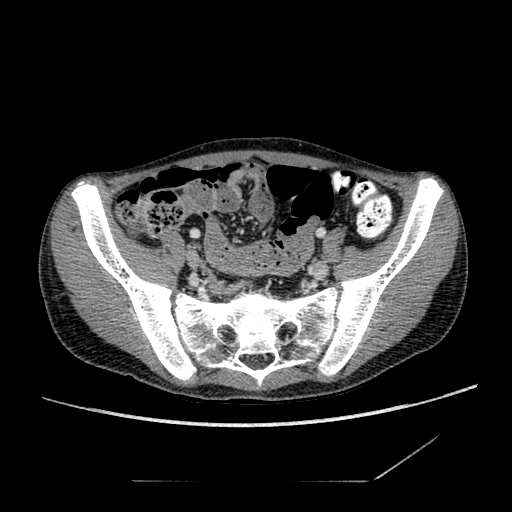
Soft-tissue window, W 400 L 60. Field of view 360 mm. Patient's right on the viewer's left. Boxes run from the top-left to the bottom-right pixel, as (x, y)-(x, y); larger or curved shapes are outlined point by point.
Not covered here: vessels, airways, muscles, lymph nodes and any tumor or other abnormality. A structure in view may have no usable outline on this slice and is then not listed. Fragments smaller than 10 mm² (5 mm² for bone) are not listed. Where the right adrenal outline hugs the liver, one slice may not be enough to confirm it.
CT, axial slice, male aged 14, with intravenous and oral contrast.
Structures:
Large intestine: outline (128, 188) (135, 188) (143, 194) (159, 189) (175, 190) (179, 193) (185, 205) (185, 220) (179, 226) (162, 233) (158, 237) (133, 235) (118, 220) (113, 207) (116, 196); outline (335, 169) (346, 169) (360, 174) (372, 180) (382, 192) (389, 196) (392, 207) (392, 220) (383, 234) (374, 239) (367, 239) (357, 232) (357, 210) (351, 199) (349, 197) (339, 198) (334, 191) (331, 173)
Small intestine: outline (240, 162) (285, 164) (329, 172) (334, 208) (315, 230) (313, 253) (299, 270) (285, 278) (271, 274) (247, 277) (248, 283) (241, 290) (218, 296) (206, 286) (199, 258) (209, 270) (227, 282) (234, 283) (243, 276) (218, 271) (208, 264) (204, 254) (203, 218) (192, 210) (181, 189) (161, 187) (143, 191) (139, 184) (146, 176) (170, 167) (204, 169)
Bones: outline (80, 182) (97, 188) (114, 243) (129, 268) (140, 279) (171, 290) (168, 298) (170, 313) (178, 339) (195, 368) (187, 379) (176, 377) (159, 360) (136, 318) (128, 293) (102, 266) (87, 244) (78, 206) (72, 195); outline (328, 288) (337, 292) (329, 341) (317, 352) (315, 347) (298, 342) (305, 338) (295, 323) (283, 322) (274, 333) (274, 347) (278, 349) (280, 358) (274, 364) (309, 360) (271, 371) (259, 384) (245, 372) (208, 365) (233, 358) (240, 347) (238, 335) (231, 325) (226, 323) (217, 327) (222, 355) (212, 359) (205, 351) (197, 355) (188, 348) (176, 318) (178, 294) (216, 304) (229, 303) (244, 294) (259, 294) (286, 302) with a hole (258, 351) (271, 351) (275, 355) (274, 361) (262, 370) (252, 370) (238, 359) (242, 353); outline (427, 178) (434, 180) (443, 191) (436, 202) (425, 237) (416, 252) (380, 294) (354, 352) (335, 373) (325, 374) (319, 364) (338, 326) (336, 312) (344, 290) (341, 283) (370, 275) (388, 261) (400, 240) (419, 183)
Skin surface: outline (260, 137) (303, 140) (391, 170) (431, 172) (445, 181) (459, 208) (467, 244) (465, 293) (457, 317) (445, 336) (432, 348) (360, 387) (329, 397) (285, 403) (249, 399) (212, 402) (170, 395) (129, 377) (97, 369) (74, 356) (52, 328) (38, 277) (42, 233) (63, 188) (83, 174) (140, 166) (198, 144)